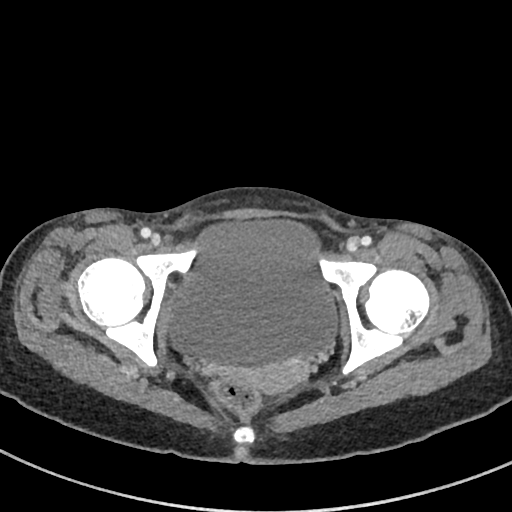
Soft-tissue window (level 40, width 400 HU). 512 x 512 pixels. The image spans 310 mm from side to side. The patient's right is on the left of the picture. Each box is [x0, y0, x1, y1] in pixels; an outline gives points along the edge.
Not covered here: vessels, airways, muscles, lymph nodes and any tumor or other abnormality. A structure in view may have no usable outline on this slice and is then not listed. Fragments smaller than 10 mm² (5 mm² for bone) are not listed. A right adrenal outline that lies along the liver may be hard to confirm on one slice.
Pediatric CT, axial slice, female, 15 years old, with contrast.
On this slice:
Right femoral head: outline 108,258 122,260 133,265 144,283 141,295 142,306 138,313 123,323 110,326 96,323 84,311 78,291 78,280 83,272 92,264. Urinary bladder at outline 264,220 296,222 317,238 317,269 333,296 335,335 312,355 288,358 256,369 219,365 183,355 170,341 170,307 180,280 198,258 204,233 219,222. The rectum is at [209, 377, 261, 417]. Uterus and cervix at [234, 361, 306, 394]. Left femoral head: outline 392,270 401,270 413,275 422,284 428,297 426,313 419,323 409,331 397,334 384,331 376,326 366,310 372,282 380,274. The other bones are at outline 192,250 195,251 195,254 187,270 181,272 175,269 166,277 152,337 156,363 149,366 135,352 109,337 106,330 111,326 117,326 128,321 136,321 142,324 151,307 154,294 152,281 137,264 136,260 139,256 183,253; [234, 428, 253, 441]; outline 323,259 334,262 349,261 372,264 376,270 358,288 355,298 355,307 360,323 366,330 380,329 390,334 398,334 402,338 398,346 369,359 347,373 344,373 343,369 349,359 352,347 347,306 340,286 324,277 320,265 320,261. The outer skin contour is at outline 243,186 290,190 359,216 418,222 467,245 490,268 510,297 510,403 459,427 389,451 316,463 250,465 197,461 128,447 77,431 1,397 1,263 29,232 52,218 79,210 120,208 153,212 210,192.